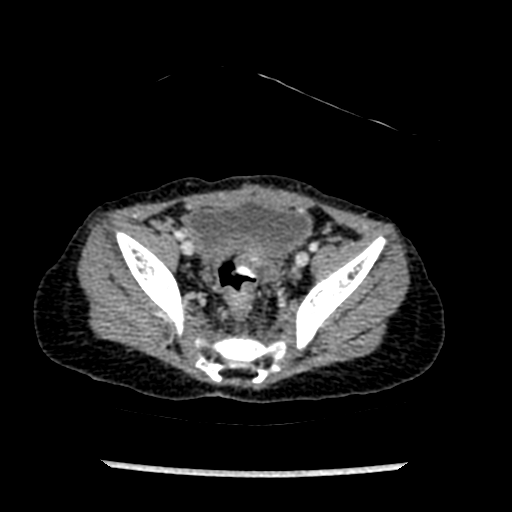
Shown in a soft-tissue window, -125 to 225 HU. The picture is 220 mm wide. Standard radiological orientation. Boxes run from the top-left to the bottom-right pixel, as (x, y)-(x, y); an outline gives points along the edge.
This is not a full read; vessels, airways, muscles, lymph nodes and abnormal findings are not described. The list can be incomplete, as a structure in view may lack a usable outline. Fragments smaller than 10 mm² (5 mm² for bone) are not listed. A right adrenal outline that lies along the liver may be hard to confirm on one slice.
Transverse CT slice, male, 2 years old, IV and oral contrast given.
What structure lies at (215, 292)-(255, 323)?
Rectum.
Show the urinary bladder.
Outline (242, 206) (252, 206) (270, 212) (304, 213) (309, 219) (308, 232) (301, 241) (285, 248) (268, 245) (252, 237) (235, 236) (206, 251) (194, 241) (187, 219) (191, 213) (199, 210) (223, 213).
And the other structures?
Large intestine: outline (233, 239) (252, 240) (275, 251) (283, 263) (279, 275) (261, 287) (241, 294) (225, 296) (212, 290) (202, 279) (201, 262) (205, 255)
Skeleton: outline (119, 232) (129, 236) (151, 252) (172, 275) (182, 306) (183, 320) (180, 333) (175, 322) (144, 291) (132, 274) (118, 243) (117, 234); (196, 355)-(222, 381); (214, 338)-(285, 361); (253, 369)-(267, 382); (272, 365)-(278, 370); outline (380, 238) (383, 241) (382, 248) (364, 278) (322, 322) (310, 340) (299, 348) (297, 346) (296, 319) (299, 307) (306, 296) (318, 283)
Outer skin contour: outline (252, 174) (300, 180) (373, 210) (402, 231) (423, 262) (438, 293) (444, 316) (441, 347) (421, 375) (385, 391) (324, 400) (276, 403) (221, 398) (167, 400) (93, 379) (60, 365) (47, 355) (34, 328) (36, 290) (46, 271) (92, 211) (116, 198) (178, 179)